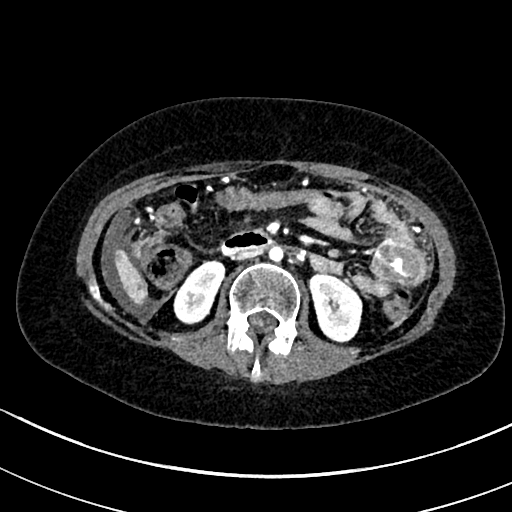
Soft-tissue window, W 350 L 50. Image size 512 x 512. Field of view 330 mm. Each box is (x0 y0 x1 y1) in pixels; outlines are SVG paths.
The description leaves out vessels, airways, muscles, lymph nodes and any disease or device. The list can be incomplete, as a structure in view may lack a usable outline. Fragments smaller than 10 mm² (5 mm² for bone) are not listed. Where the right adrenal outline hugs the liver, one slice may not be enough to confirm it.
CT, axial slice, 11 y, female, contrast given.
Structures:
Liver: outline M117 249H121L125 252L129 261L143 280L147 291V298L142 303H136L131 300L122 287L113 258L114 252Z
Large intestine: (142 244 192 289); outline M182 183H192L198 187L197 210L195 213H192L190 206L184 201H180L179 204L184 213V217L181 222L171 228H166L158 225L155 221L156 208L162 204L174 201L176 199L174 194V187Z; (214 186 339 210); (382 287 411 321)
Right kidney: (173 261 224 323)
Duodenum: (222 228 273 255)
Small intestine: (243 215 250 222); outline M344 191L359 192L381 202L403 222L426 260L425 275L418 285H398L387 295L375 297L363 292L353 281L355 274L373 279L376 277L369 266L376 248L390 236L388 226L372 218L370 204L354 221L342 222L352 231L350 240L327 235L300 221L316 215L308 210L306 205L309 202L336 200Z; (309 254 343 275)
Spinal canal: (250 312 274 333)
Left kidney: outline M317 274L336 277L352 289L361 300L362 308L359 326L356 333L348 341L341 342L331 339L320 328L309 288L310 279Z
Bones: (91 287 99 298); outline M256 264H270L284 270L297 285L299 305L295 316L296 334L285 355L276 354L269 348L270 342L276 337L274 330L280 323L273 314L263 308L246 318L248 328L245 334L252 341V350L238 347L232 350V345L228 346L230 290L240 274Z; (252 360 259 375)
Skin surface: outline M226 96L301 98L362 108L407 126L445 157L462 179L481 215L501 280L505 310L503 337L494 360L480 375L444 395L374 419L310 429H238L175 421L145 413L84 385L48 364L35 352L18 322L16 286L30 238L56 191L102 143L135 120L168 106Z